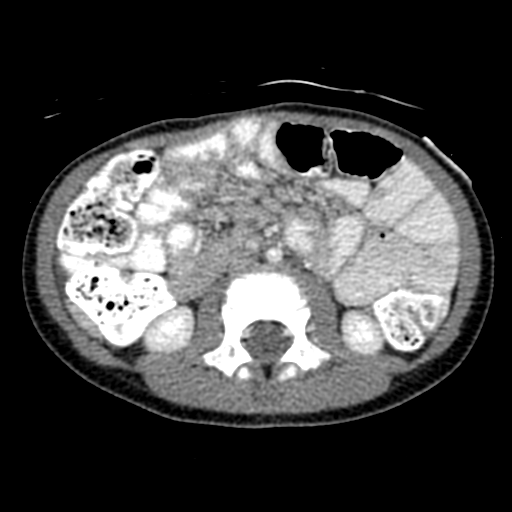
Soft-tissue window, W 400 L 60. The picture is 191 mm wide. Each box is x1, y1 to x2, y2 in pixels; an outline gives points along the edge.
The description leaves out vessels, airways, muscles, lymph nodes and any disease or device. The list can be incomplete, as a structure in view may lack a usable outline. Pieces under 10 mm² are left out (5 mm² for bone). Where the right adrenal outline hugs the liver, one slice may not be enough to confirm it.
CT, axial slice, boy, 2 years old, with intravenous and oral contrast.
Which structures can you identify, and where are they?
Large bowel: outline [133, 148, 154, 150, 160, 163, 158, 175, 130, 212, 139, 227, 137, 240, 128, 251, 98, 252, 96, 257, 108, 266, 163, 276, 176, 303, 154, 317, 134, 344, 118, 348, 65, 293, 65, 282, 56, 263, 55, 240, 64, 212, 82, 185, 112, 156]; outline [282, 120, 371, 130, 399, 144, 406, 155, 393, 171, 371, 183, 339, 174, 335, 170, 325, 178, 303, 177, 289, 169, 274, 145, 273, 134]; outline [399, 288, 432, 294, 451, 293, 449, 309, 442, 325, 418, 349, 413, 351, 404, 352, 393, 347, 372, 311, 371, 304, 374, 300]
Liver: x1=64 y1=299 x2=102 y2=339
Small bowel: outline [243, 116, 277, 119, 270, 134, 272, 147, 290, 172, 306, 180, 344, 176, 377, 185, 409, 156, 414, 159, 446, 199, 459, 227, 460, 261, 452, 289, 434, 292, 399, 285, 363, 305, 342, 305, 334, 297, 331, 283, 308, 269, 290, 252, 278, 222, 269, 223, 250, 234, 221, 277, 186, 302, 178, 299, 162, 271, 113, 265, 98, 258, 99, 254, 127, 254, 136, 246, 141, 226, 133, 211, 162, 171, 163, 148, 207, 135]
Right kidney: x1=142 y1=305 x2=194 y2=351
Left kidney: x1=341 y1=310 x2=384 y2=355
Bone: outline [245, 274, 276, 274, 292, 279, 300, 296, 306, 301, 304, 306, 309, 309, 305, 336, 329, 356, 306, 370, 294, 362, 281, 361, 292, 345, 294, 336, 286, 333, 288, 328, 281, 321, 261, 318, 249, 323, 239, 338, 250, 361, 240, 364, 231, 375, 208, 364, 204, 355, 218, 348, 224, 338, 222, 307, 227, 300, 226, 291, 236, 278]; x1=238 y1=368 x2=248 y2=377; x1=279 y1=364 x2=296 y2=379
Body surface (skin): outline [280, 102, 325, 104, 374, 116, 427, 139, 464, 172, 483, 208, 494, 251, 491, 300, 481, 331, 469, 353, 442, 381, 396, 407, 354, 421, 310, 427, 233, 428, 177, 421, 128, 403, 80, 377, 42, 340, 24, 300, 22, 256, 25, 237, 32, 214, 48, 185, 65, 166, 87, 150, 137, 126, 161, 119]